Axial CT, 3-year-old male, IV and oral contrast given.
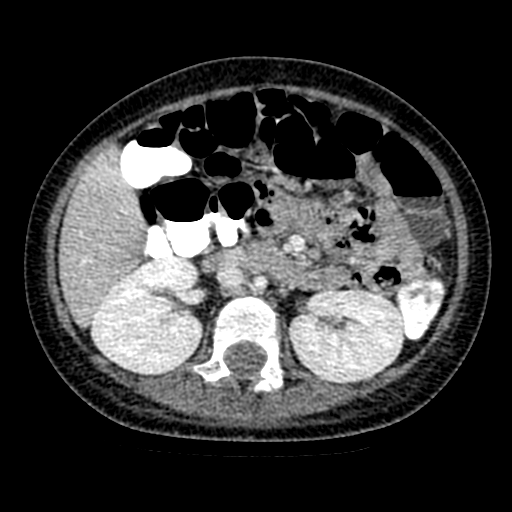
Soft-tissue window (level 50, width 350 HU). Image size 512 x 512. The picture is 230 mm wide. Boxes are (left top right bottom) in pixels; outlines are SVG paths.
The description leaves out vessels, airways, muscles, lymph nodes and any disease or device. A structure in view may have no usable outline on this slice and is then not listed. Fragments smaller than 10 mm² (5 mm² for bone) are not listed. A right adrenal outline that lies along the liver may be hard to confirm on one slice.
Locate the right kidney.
Outline M163 258H180L196 265L199 279L182 296L178 308L184 315H193L201 322L203 334L195 351L177 367L159 374H140L120 367L99 350L91 335V324L102 300L118 281L136 268Z.
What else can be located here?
Spinal canal: outline M240 342L254 343L265 354V360L261 368L257 372L248 376H243L234 372L228 366L224 358L225 350L229 346Z
Liver: outline M112 145L118 147L121 179L137 200L145 236L138 263L104 293L88 325L82 327L70 312L60 281V231L64 212L79 180L97 157Z
Pancreas: (250 241 272 254)
Duodenum: outline M231 249H242L254 255L313 273L341 271L345 273L349 283L326 290H308L286 283L254 265H233L210 271L202 269L201 263L205 259L219 252Z
Small intestine: outline M266 87L296 90L369 116L396 129L413 143L438 175L450 210L451 238L436 277L410 280L391 296L354 285L350 279V266L332 262L302 233L260 234L254 223L257 201L254 184L244 176L223 183L213 181L200 164L176 143L184 110L189 106L225 94Z
Large intestine: outline M175 109L182 110L175 145L199 166L203 175L219 186L245 179L253 187L251 235L224 247L212 229L209 235L213 248L208 252L191 258L167 255L145 259L146 221L138 197L121 174L119 157L123 147L144 123Z; outline M438 277L443 282L444 287L441 306L424 333L416 339H409L404 331L403 317L396 301V294L405 284L417 280L429 281Z
Left kidney: outline M332 290L377 294L390 301L401 316L400 352L383 370L362 381H325L307 369L292 348L290 322L308 312V301L313 296Z
Bones: outline M246 297L261 300L274 313L273 333L278 348L281 384L268 390L255 388L261 381L260 372L268 356L265 349L253 339H240L224 350L222 360L229 371L226 376L210 381L194 368L205 364L212 357L215 330L221 311L232 301Z
Skin surface: outline M236 56L314 60L344 68L380 84L409 103L441 132L466 165L479 190L491 241L489 291L481 324L463 362L445 386L421 408L396 423L350 437L289 443L199 441L153 435L116 423L88 405L60 377L40 345L26 302L24 246L32 205L52 164L90 121L132 91L187 66Z